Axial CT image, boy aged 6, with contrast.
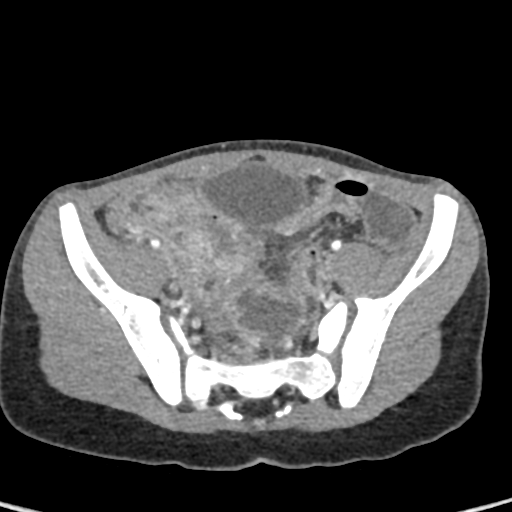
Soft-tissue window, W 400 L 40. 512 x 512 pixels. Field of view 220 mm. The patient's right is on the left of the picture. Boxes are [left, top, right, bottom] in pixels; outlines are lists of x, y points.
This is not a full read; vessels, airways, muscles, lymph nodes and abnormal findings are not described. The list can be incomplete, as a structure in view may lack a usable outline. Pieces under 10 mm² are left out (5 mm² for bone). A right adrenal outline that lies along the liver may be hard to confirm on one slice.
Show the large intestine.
At [106, 198, 124, 233]; outline 310,245 319,246 321,251 319,284 316,292 306,301 305,316 297,331 276,346 242,335 234,325 229,311 235,296 256,280 287,282 292,256; outline 341,178 365,182 408,206 416,218 411,238 399,247 385,248 369,239 360,220 337,211 329,212 310,228 287,233 275,230 305,211 321,186; 19.6 cm².
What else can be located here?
Small intestine: outline 160,181 185,185 214,212 248,230 257,242 259,254 253,267 217,297 206,299 192,291 174,248 161,237 124,236 126,207 123,194 137,186; 16.6 cm²
Urinary bladder: outline 246,161 268,163 295,175 307,194 303,207 280,223 251,225 222,215 199,196 195,189 199,180; 9.9 cm²
Bones: outline 67,203 75,208 90,249 113,281 127,292 145,297 159,307 159,322 179,358 181,399 176,404 168,403 161,397 118,321 76,275 67,256 59,217 60,207; outline 171,317 177,322 181,320 179,326 189,348 205,360 214,360 227,366 248,366 288,358 308,358 317,353 329,362 334,383 319,397 312,399 297,385 286,381 270,394 257,397 244,395 230,384 217,382 209,387 202,407 199,400 193,400 186,394 186,366 191,355 185,352 172,330; [219, 403, 241, 419]; [276, 405, 290, 416]; [318, 302, 346, 353]; outline 436,194 448,196 458,206 447,253 434,271 396,308 366,388 355,405 344,407 340,403 338,385 342,376 342,348 358,312 355,299 385,297 403,281 419,257 430,232
Skin surface: outline 241,139 286,139 335,147 391,168 438,178 466,197 483,229 489,272 481,392 469,418 434,441 386,459 320,468 255,467 235,471 202,471 87,455 38,441 1,418 1,276 26,222 41,201 54,190 73,182 105,176 195,146